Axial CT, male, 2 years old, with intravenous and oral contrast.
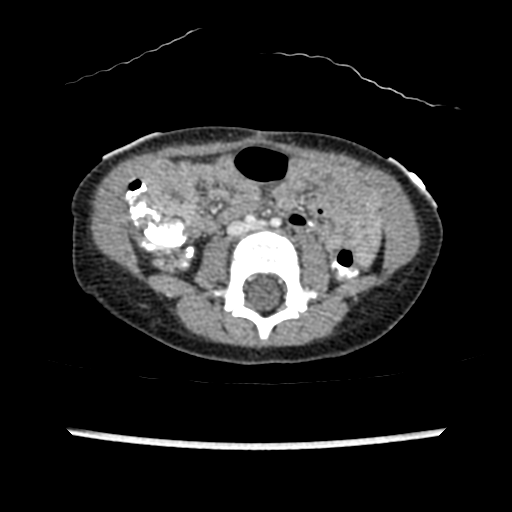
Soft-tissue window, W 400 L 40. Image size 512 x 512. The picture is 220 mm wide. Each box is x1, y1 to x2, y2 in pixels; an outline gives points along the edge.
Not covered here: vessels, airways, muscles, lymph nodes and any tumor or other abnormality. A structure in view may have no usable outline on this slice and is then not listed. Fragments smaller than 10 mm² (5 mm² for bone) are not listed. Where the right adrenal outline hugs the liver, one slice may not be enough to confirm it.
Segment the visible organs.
Large intestine: outline [135, 176, 141, 176, 147, 186, 146, 204, 158, 212, 161, 217, 159, 221, 154, 221, 146, 213, 144, 216, 145, 224, 138, 229, 140, 235, 150, 243, 164, 248, 183, 250, 191, 246, 193, 248, 193, 256, 189, 268, 186, 271, 179, 268, 174, 268, 172, 271, 164, 271, 157, 268, 152, 263, 152, 260, 157, 257, 146, 252, 129, 235, 132, 218, 126, 201, 126, 184]; x1=328 y1=247 x2=358 y2=280. The small intestine is at outline [254, 143, 273, 146, 308, 160, 346, 166, 373, 187, 381, 201, 383, 215, 379, 248, 368, 269, 360, 265, 354, 246, 338, 245, 328, 251, 313, 233, 293, 230, 286, 219, 277, 216, 271, 208, 233, 219, 218, 231, 182, 248, 159, 245, 142, 236, 140, 229, 146, 225, 147, 215, 154, 223, 163, 219, 162, 214, 147, 202, 149, 189, 141, 171, 146, 165, 160, 159, 183, 159, 212, 165, 219, 156]. Bones: outline [261, 231, 276, 233, 290, 242, 299, 269, 299, 284, 305, 292, 315, 293, 315, 297, 306, 301, 304, 311, 299, 312, 296, 318, 276, 323, 264, 339, 260, 337, 257, 326, 251, 320, 232, 315, 231, 311, 224, 308, 224, 298, 214, 293, 216, 290, 225, 289, 230, 282, 237, 245, 245, 237] with a hole [268, 271, 276, 273, 285, 281, 287, 307, 268, 318, 262, 318, 243, 305, 242, 285, 249, 275]. Skin surface: outline [202, 126, 336, 136, 398, 162, 421, 181, 439, 215, 441, 245, 423, 289, 392, 328, 368, 345, 338, 357, 301, 363, 231, 364, 174, 349, 119, 320, 87, 293, 76, 277, 72, 259, 72, 203, 82, 180, 106, 155, 138, 138].